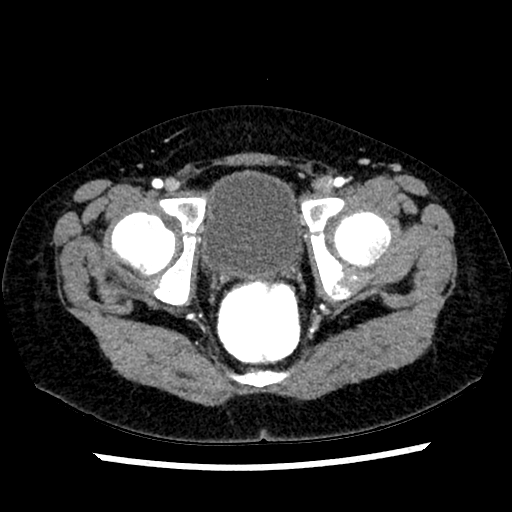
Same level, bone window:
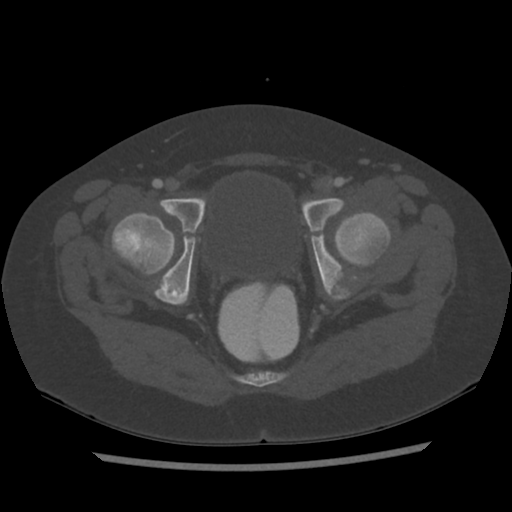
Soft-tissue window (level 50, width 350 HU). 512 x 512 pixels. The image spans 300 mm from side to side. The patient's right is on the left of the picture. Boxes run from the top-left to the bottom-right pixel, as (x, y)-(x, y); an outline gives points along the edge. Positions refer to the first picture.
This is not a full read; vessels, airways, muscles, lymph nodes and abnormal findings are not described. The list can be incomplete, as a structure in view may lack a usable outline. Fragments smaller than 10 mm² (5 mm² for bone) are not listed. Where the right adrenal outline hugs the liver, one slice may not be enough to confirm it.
CT, axial slice, boy aged 10, contrast-enhanced.
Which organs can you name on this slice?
Right femoral head, urinary bladder, rectum and left femoral head.
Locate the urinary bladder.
Outline (245, 170) (275, 176) (287, 183) (293, 192) (302, 254) (295, 266) (282, 273) (232, 274) (212, 269) (202, 259) (210, 188) (220, 178).
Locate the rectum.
Outline (264, 277) (282, 279) (293, 288) (299, 312) (299, 341) (295, 349) (282, 359) (265, 364) (248, 364) (232, 356) (220, 342) (216, 326) (218, 308) (222, 296) (232, 285) (246, 279).
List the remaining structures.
- Right femoral head: outline (138, 212) (151, 214) (159, 218) (173, 234) (174, 239) (173, 251) (168, 262) (162, 268) (150, 274) (143, 274) (121, 261) (114, 254) (111, 246) (112, 233) (116, 224) (126, 216)
- Left femoral head: outline (358, 212) (367, 212) (376, 215) (386, 224) (389, 230) (389, 245) (380, 258) (372, 265) (358, 266) (348, 262) (339, 254) (335, 245) (334, 236) (340, 223) (345, 218)
- Other bones: outline (192, 197) (201, 198) (205, 201) (204, 213) (194, 232) (195, 245) (187, 299) (181, 304) (172, 304) (158, 298) (154, 291) (159, 287) (162, 276) (175, 264) (184, 250) (181, 235) (182, 225) (176, 216) (167, 213) (159, 203) (161, 200) (169, 198); outline (268, 371) (277, 374) (283, 373) (286, 375) (279, 381) (262, 386) (242, 383) (233, 377) (245, 376) (249, 373) (264, 373); outline (323, 198) (338, 198) (343, 201) (341, 209) (326, 219) (321, 231) (324, 236) (325, 248) (342, 267) (341, 271) (343, 275) (336, 283) (349, 292) (347, 296) (340, 299) (333, 298) (324, 289) (309, 236) (310, 228) (306, 223) (302, 211) (302, 204) (304, 202)
- Outer skin contour: outline (244, 104) (307, 112) (375, 138) (443, 174) (468, 192) (484, 210) (510, 257) (510, 298) (485, 367) (459, 395) (402, 423) (352, 437) (311, 443) (186, 445) (149, 439) (105, 425) (74, 411) (35, 383) (20, 353) (1, 298) (1, 266) (24, 213) (57, 181) (145, 129) (191, 112)